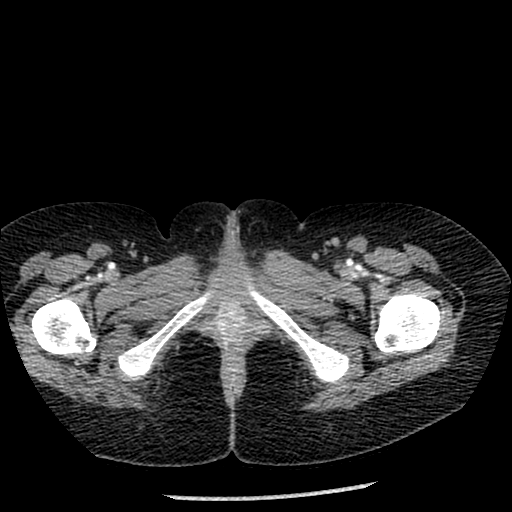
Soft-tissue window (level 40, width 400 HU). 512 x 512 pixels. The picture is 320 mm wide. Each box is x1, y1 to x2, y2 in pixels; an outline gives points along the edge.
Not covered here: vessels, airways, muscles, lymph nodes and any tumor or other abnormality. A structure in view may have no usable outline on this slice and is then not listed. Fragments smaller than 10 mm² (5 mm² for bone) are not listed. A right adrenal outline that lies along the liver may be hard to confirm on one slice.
CT, axial slice, female, 12 years old, IV and oral contrast given.
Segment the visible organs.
| Structure | Location |
|---|---|
| Upper right femur | outline [64, 299, 72, 301, 85, 320, 89, 333, 94, 339, 94, 345, 91, 349, 57, 353, 43, 348, 38, 342, 32, 326, 34, 314, 41, 307] |
| Upper left femur | outline [396, 296, 420, 297, 436, 305, 439, 324, 433, 339, 427, 345, 416, 349, 397, 351, 383, 351, 378, 347, 376, 333, 382, 309] |
| Remaining bones | outline [202, 297, 205, 297, 206, 299, 200, 309, 164, 342, 156, 352, 149, 368, 143, 374, 130, 376, 122, 370, 119, 365, 119, 356, 148, 340, 185, 306]; outline [252, 291, 283, 310, 297, 326, 312, 339, 346, 356, 348, 359, 348, 367, 344, 374, 333, 381, 327, 381, 319, 377, 305, 351, 261, 308, 250, 293] |
| Body surface (skin) | outline [251, 199, 273, 200, 300, 215, 327, 206, 358, 202, 412, 204, 446, 216, 471, 233, 510, 275, 510, 297, 479, 379, 460, 407, 444, 419, 380, 449, 338, 461, 314, 465, 257, 465, 226, 457, 191, 467, 142, 467, 101, 457, 54, 412, 20, 355, 1, 297, 1, 229, 34, 210, 70, 202, 126, 204, 139, 208, 158, 223, 166, 225, 182, 209, 196, 202, 234, 205] |